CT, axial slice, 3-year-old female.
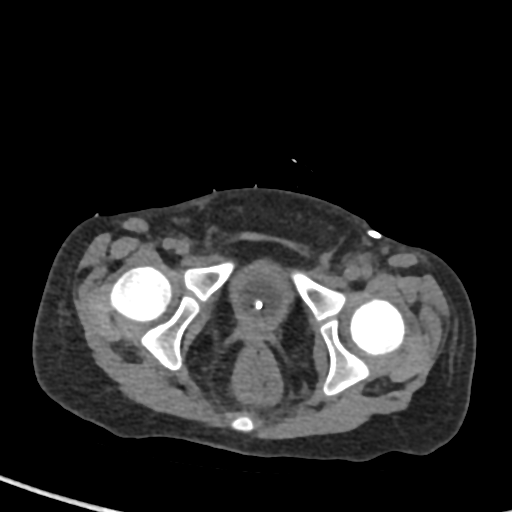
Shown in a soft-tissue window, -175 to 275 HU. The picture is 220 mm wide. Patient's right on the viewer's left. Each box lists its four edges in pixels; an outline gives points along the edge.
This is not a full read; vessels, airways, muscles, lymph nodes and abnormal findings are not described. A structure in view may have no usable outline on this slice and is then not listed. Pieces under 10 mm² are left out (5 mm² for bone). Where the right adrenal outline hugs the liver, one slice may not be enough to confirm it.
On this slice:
| Label | Position |
|---|---|
| Right femoral head | outline (138, 267) (148, 267) (158, 272) (167, 281) (170, 289) (169, 298) (164, 310) (146, 320) (129, 319) (116, 311) (110, 302) (110, 292) (116, 281) (127, 271) |
| Urinary bladder | outline (262, 258) (282, 268) (291, 285) (293, 298) (287, 313) (277, 326) (267, 330) (254, 330) (244, 326) (236, 317) (230, 296) (230, 283) (238, 270) |
| Rectum | outline (249, 339) (258, 339) (265, 342) (275, 355) (279, 366) (283, 388) (282, 396) (275, 404) (266, 408) (255, 408) (241, 404) (234, 398) (230, 388) (232, 373) (242, 344) |
| Uterus and cervix | left=237, top=328, right=274, bottom=339 |
| Left femoral head | outline (370, 299) (387, 300) (397, 308) (403, 318) (403, 341) (394, 351) (385, 355) (371, 355) (363, 351) (352, 341) (350, 336) (349, 326) (352, 314) |
| Other bones | outline (186, 296) (192, 298) (197, 303) (198, 310) (181, 334) (179, 341) (180, 366) (177, 369) (171, 369) (165, 366) (142, 343) (141, 339) (151, 329) (169, 321) (177, 311) (183, 298); left=184, top=263, right=232, bottom=300; left=233, top=418, right=252, bottom=429; outline (298, 273) (304, 275) (313, 282) (329, 290) (341, 294) (345, 299) (340, 309) (333, 315) (329, 315) (319, 320) (298, 291) (293, 278) (293, 276); outline (332, 320) (337, 322) (337, 338) (339, 342) (349, 353) (362, 361) (368, 370) (368, 374) (364, 378) (342, 390) (328, 395) (324, 391) (324, 385) (330, 370) (330, 353) (321, 328) |
| Skin surface | outline (249, 187) (298, 192) (330, 202) (355, 214) (380, 232) (434, 254) (455, 273) (465, 289) (473, 313) (475, 363) (464, 418) (452, 437) (440, 447) (423, 454) (390, 454) (366, 461) (249, 456) (177, 439) (116, 435) (65, 409) (43, 389) (35, 372) (32, 353) (36, 315) (52, 263) (76, 227) (96, 216) (164, 206) (211, 192) |